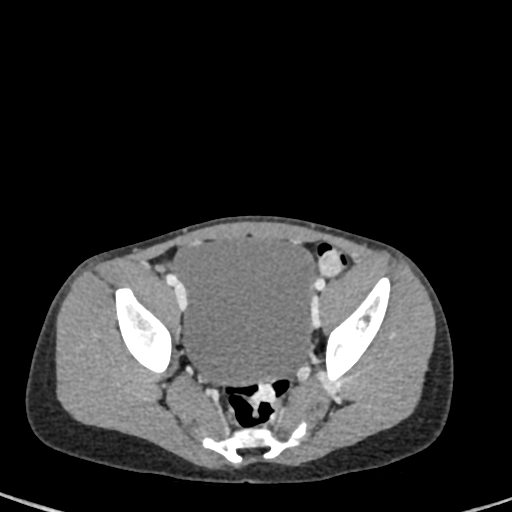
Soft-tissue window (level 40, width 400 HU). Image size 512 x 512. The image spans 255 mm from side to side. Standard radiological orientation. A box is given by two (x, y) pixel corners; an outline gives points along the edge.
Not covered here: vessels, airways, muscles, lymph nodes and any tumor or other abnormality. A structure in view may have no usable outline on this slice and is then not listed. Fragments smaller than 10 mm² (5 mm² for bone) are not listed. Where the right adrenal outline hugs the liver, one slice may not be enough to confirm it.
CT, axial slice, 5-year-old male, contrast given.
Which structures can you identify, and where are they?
Large intestine: outline (324, 241) (334, 245) (341, 250) (348, 261) (347, 267) (343, 272) (339, 275) (330, 278) (325, 277) (322, 274) (316, 257) (316, 246) (320, 242). The urinary bladder is at outline (237, 238) (291, 242) (312, 257) (317, 275) (307, 298) (309, 351) (303, 362) (287, 375) (212, 382) (197, 372) (186, 349) (184, 328) (188, 298) (172, 265) (178, 252) (186, 245). The rectum is at outline (280, 378) (288, 378) (292, 383) (280, 402) (272, 425) (239, 428) (230, 422) (228, 406) (222, 392) (223, 386). Skeleton at outline (121, 288) (130, 289) (136, 300) (165, 327) (170, 335) (170, 358) (162, 372) (155, 372) (141, 364) (130, 352) (123, 339) (116, 311) (116, 291); outline (302, 423) (305, 424) (305, 432) (296, 439) (297, 443) (295, 445) (285, 447) (277, 455) (271, 458) (264, 456) (271, 449) (271, 447) (267, 444) (263, 446) (237, 447) (235, 452) (241, 458) (241, 460) (238, 462) (230, 461) (221, 453) (205, 447) (203, 444) (205, 438) (209, 438) (215, 442) (222, 442) (232, 438) (236, 433) (244, 430) (252, 431) (262, 429) (267, 430) (276, 441) (285, 443) (290, 439) (294, 431); outline (382, 278) (386, 278) (389, 282) (389, 295) (382, 321) (372, 340) (355, 363) (338, 378) (331, 381) (327, 376) (326, 366) (326, 348) (330, 334) (360, 306). Outer skin contour at outline (236, 215) (286, 216) (338, 228) (388, 244) (418, 266) (443, 308) (454, 365) (449, 414) (440, 434) (430, 445) (395, 463) (314, 484) (254, 486) (187, 483) (155, 475) (115, 471) (66, 457) (38, 438) (26, 413) (28, 372) (48, 309) (69, 275) (84, 261) (102, 252) (198, 222).